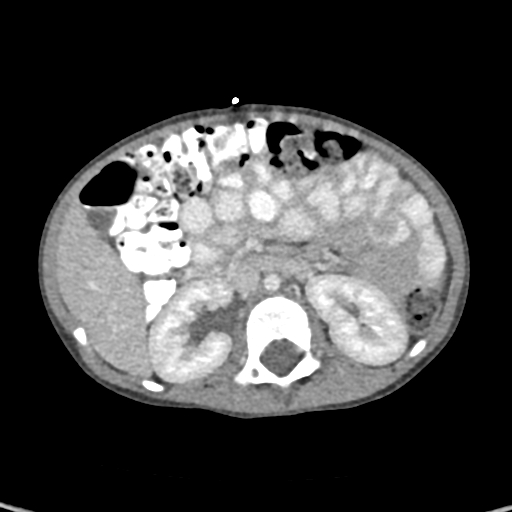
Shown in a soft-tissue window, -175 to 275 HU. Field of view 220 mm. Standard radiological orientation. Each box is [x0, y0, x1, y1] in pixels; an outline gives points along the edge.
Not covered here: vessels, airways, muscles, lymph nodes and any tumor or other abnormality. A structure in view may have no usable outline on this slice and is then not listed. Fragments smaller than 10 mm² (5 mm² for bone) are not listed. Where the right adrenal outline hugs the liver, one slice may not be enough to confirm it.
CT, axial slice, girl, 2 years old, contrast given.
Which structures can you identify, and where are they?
| Structure | Location |
|---|---|
| Vertebral canal | [262, 341, 300, 376] |
| Liver | outline 74,202 81,209 86,225 114,251 123,268 139,278 146,355 151,371 149,377 134,375 106,360 90,341 83,325 73,320 62,297 55,269 55,242 64,211 |
| Gallbladder | [85, 209, 113, 232] |
| Duodenum | outline 266,254 273,254 280,257 282,259 281,267 275,270 264,270 250,265 243,265 238,267 228,276 204,275 185,280 182,278 182,271 190,266 198,268 208,268 232,258 245,258 252,255 |
| Small bowel | outline 369,150 397,164 428,202 446,247 446,273 441,285 410,283 395,303 382,287 351,273 319,271 300,282 281,275 286,260 336,261 340,254 322,243 256,236 245,238 226,257 213,263 194,263 194,245 182,226 180,208 188,201 208,198 226,176 246,173 260,164 279,179 303,178 345,166 |
| Large bowel | outline 246,116 283,117 349,132 361,137 365,146 349,161 301,176 280,177 255,161 243,171 222,175 206,196 183,201 177,208 177,220 191,247 191,258 179,272 180,282 175,291 146,324 142,278 124,266 107,235 116,215 115,209 81,205 77,198 78,189 102,165 131,147 196,122; [399, 284, 446, 334] |
| Right kidney | outline 203,278 227,280 232,285 233,293 227,307 205,309 195,317 191,326 191,344 196,346 210,331 217,330 229,335 231,349 219,367 198,379 184,383 165,381 155,373 150,362 150,327 181,287 |
| Left kidney | outline 326,273 354,276 388,296 408,333 407,345 399,358 384,365 370,365 347,356 334,344 328,335 328,324 317,314 306,295 304,283 312,276 |
| Bone | [74, 327, 86, 344]; [142, 380, 162, 391]; outline 275,296 282,296 297,303 305,312 311,334 309,352 319,365 310,374 295,379 286,386 272,382 239,383 235,378 248,358 246,328 250,313 260,302 with a hole 282,337 305,350 306,356 287,376 279,378 260,363 259,355 271,340; [410, 340, 425, 356] |
| Body surface (skin) | outline 237,104 316,110 373,132 424,166 453,203 463,227 469,256 465,304 443,348 422,370 394,391 352,407 257,418 158,406 131,399 97,382 81,368 57,334 41,295 38,254 46,219 60,194 127,136 178,114 |